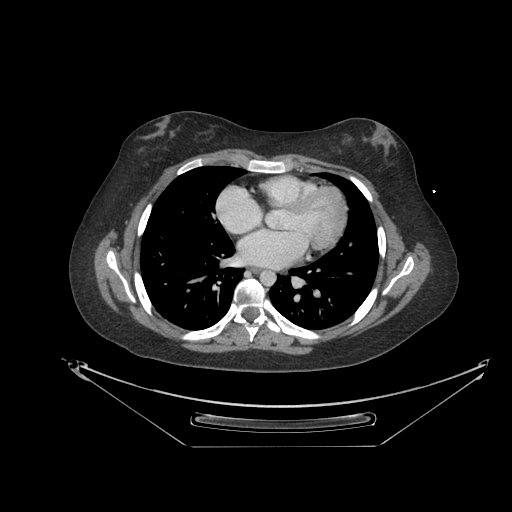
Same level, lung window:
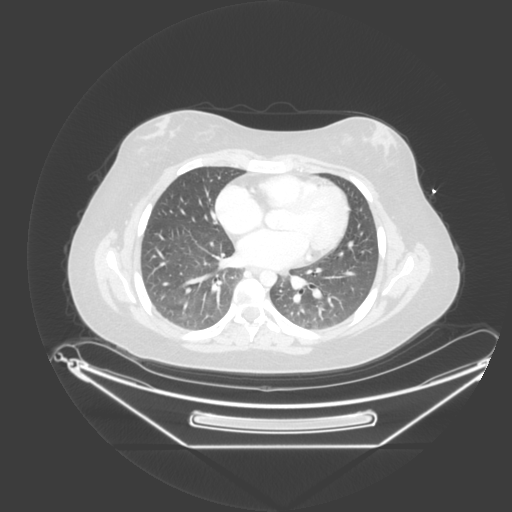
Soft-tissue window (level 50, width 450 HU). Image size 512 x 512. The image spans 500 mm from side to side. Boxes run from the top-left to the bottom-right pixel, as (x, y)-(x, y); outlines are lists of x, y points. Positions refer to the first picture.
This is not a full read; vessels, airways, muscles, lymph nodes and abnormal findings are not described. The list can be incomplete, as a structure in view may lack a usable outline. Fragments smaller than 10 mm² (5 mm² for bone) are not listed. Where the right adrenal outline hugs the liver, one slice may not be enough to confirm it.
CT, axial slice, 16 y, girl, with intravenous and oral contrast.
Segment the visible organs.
- Vertebral canal: (242, 307)-(259, 319)
- Right lung: outline (202, 166) (229, 166) (243, 171) (219, 192) (210, 212) (213, 222) (221, 225) (234, 249) (227, 257) (223, 253) (214, 257) (218, 269) (237, 268) (241, 275) (233, 287) (225, 313) (208, 327) (190, 329) (163, 316) (153, 304) (142, 278) (140, 252) (152, 208) (160, 195) (181, 174) with a hole (201, 275) (207, 277) (200, 283) (186, 283) with a hole (218, 279) (222, 282) (219, 302) (211, 290) (211, 284); area 109.9 cm²
- Left lung: outline (325, 174) (348, 180) (367, 201) (375, 224) (377, 268) (369, 292) (350, 315) (332, 325) (308, 328) (291, 321) (275, 307) (272, 287) (280, 276) (283, 279) (288, 277) (294, 290) (306, 286) (307, 281) (299, 275) (292, 275) (291, 270) (309, 266) (325, 256) (337, 246) (346, 231) (350, 210) (346, 195) with a hole (347, 271) (351, 271) (353, 274) (348, 276) (345, 273) with a hole (315, 287) (322, 293) (320, 298) (311, 294) with a hole (296, 292) (302, 295) (297, 304) (292, 299) with a hole (319, 307) (323, 308) (321, 317) (317, 314); area 69.9 cm²
- Heart: outline (252, 173) (304, 175) (332, 183) (342, 193) (346, 204) (345, 226) (336, 243) (316, 260) (288, 269) (276, 270) (246, 262) (217, 215) (216, 200) (231, 182); area 96.1 cm²
- Esophagus: (248, 267)-(260, 274)
- Right breast: outline (188, 111) (213, 116) (245, 128) (249, 136) (246, 144) (189, 157) (141, 177) (124, 177) (111, 171) (124, 141) (135, 130) (161, 116); area 51.5 cm²
- Left breast: outline (353, 118) (383, 125) (406, 145) (415, 168) (415, 180) (408, 188) (380, 191) (367, 176) (352, 167) (296, 153) (291, 149) (290, 141) (294, 134) (320, 130); area 51.9 cm²
- Bone: outline (110, 251) (113, 252) (116, 260) (117, 269) (127, 282) (129, 291) (134, 301) (132, 301) (126, 293) (124, 284) (120, 276) (108, 265) (106, 257) (108, 252); outline (136, 274) (140, 276) (143, 287) (149, 299) (149, 313) (144, 309) (136, 291) (134, 280); outline (148, 205) (151, 208) (145, 227) (143, 231) (140, 234) (138, 234) (138, 224) (140, 218); outline (197, 159) (201, 162) (200, 165) (185, 170) (181, 173) (178, 173) (178, 170) (188, 162); outline (232, 304) (235, 304) (238, 307) (243, 304) (246, 305) (241, 309) (240, 312) (240, 315) (245, 320) (244, 323) (234, 321) (234, 314) (220, 332) (214, 336) (197, 340) (185, 338) (185, 336) (190, 332) (204, 330) (216, 324) (225, 316); (234, 295)-(235, 299); outline (247, 279) (256, 280) (263, 288) (264, 293) (261, 301) (262, 303) (265, 300) (267, 300) (275, 310) (283, 317) (296, 326) (314, 333) (316, 337) (303, 338) (300, 336) (287, 334) (281, 329) (278, 332) (270, 329) (268, 327) (268, 323) (271, 322) (276, 325) (277, 322) (274, 316) (263, 306) (262, 309) (266, 318) (261, 324) (255, 322) (254, 320) (260, 314) (260, 307) (258, 305) (253, 304) (257, 304) (260, 300) (257, 300) (254, 295) (251, 295) (251, 291) (248, 293) (243, 288) (240, 288) (236, 292) (237, 286); (246, 326)-(257, 340); (248, 160)-(284, 172); outline (352, 177) (360, 181) (367, 188) (371, 195) (371, 200) (369, 200) (353, 182) (351, 179); outline (373, 290) (376, 291) (376, 296) (371, 307) (359, 321) (353, 324) (352, 322) (355, 318) (356, 311); (378, 228)-(385, 255); outline (409, 257) (411, 257) (413, 261) (413, 267) (410, 272) (400, 276) (392, 284) (387, 292) (383, 293) (383, 291) (389, 285) (392, 278) (395, 277) (403, 269) (404, 264)
- Body surface (skin): outline (184, 110) (212, 114) (246, 128) (267, 132) (316, 130) (349, 118) (368, 118) (391, 129) (409, 149) (419, 187) (445, 228) (455, 252) (457, 289) (447, 308) (408, 339) (373, 359) (320, 371) (255, 373) (186, 367) (135, 355) (99, 335) (83, 319) (72, 295) (68, 262) (74, 236) (126, 138) (154, 118)